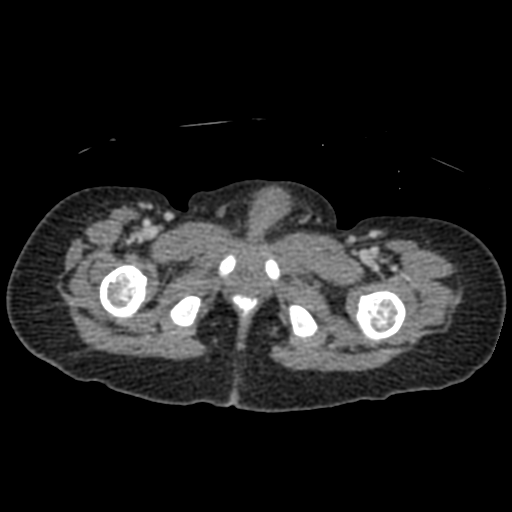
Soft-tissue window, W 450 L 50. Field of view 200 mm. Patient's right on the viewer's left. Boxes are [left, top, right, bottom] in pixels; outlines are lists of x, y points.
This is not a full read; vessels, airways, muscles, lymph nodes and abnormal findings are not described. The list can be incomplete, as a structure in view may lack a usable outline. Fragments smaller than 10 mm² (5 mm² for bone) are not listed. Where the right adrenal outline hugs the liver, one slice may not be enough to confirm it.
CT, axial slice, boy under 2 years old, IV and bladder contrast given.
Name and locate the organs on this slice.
| Structure | Location |
|---|---|
| Rectum | [229, 292, 259, 317] |
| Right proximal femur | [99, 264, 147, 317] |
| Left proximal femur | [356, 290, 406, 340] |
| Other bones | [170, 296, 200, 326]; [220, 255, 235, 275]; [265, 259, 279, 279]; [289, 305, 317, 337] |
| Skin surface | outline 254,179 285,181 307,187 348,222 389,216 425,217 457,225 477,237 496,260 510,292 509,306 484,363 464,379 439,388 332,407 266,412 206,404 170,404 126,394 62,372 36,356 19,339 5,309 4,289 29,236 60,201 96,187 135,187 174,201 184,201 225,184 |